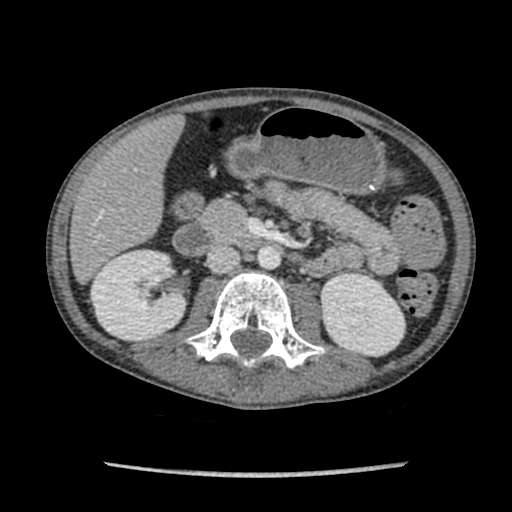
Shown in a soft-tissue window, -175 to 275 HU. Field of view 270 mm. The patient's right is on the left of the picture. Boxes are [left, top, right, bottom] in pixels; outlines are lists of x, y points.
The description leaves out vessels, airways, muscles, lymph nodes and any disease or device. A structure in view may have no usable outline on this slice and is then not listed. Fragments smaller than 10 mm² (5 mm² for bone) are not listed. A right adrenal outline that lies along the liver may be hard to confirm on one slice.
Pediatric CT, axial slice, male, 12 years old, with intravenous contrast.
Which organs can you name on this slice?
Liver, right kidney, large intestine, duodenum, pancreas, stomach, small intestine and left kidney.
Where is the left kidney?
Outline 344,273 362,274 375,280 401,309 405,322 404,334 390,352 381,356 364,355 342,347 328,333 321,310 321,290 329,279; about 15.1 cm² on this slice.
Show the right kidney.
Outline 142,248 158,249 171,256 173,275 167,286 170,290 178,288 183,291 185,309 180,320 169,330 148,339 125,340 101,327 91,303 90,289 95,275 108,262; about 18.9 cm² on this slice.
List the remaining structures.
- Liver: outline 175,113 182,115 183,126 165,163 162,208 155,231 110,257 85,284 79,283 71,264 70,223 82,185 98,160 116,142 147,122; about 29.7 cm² on this slice
- Large intestine: outline 185,189 192,189 199,192 203,196 205,204 203,209 197,216 190,219 181,220 172,214 170,207 176,195; outline 215,116 223,116 227,119 228,127 225,134 222,137 212,139 206,132 203,131 193,138 186,133 187,126 193,119 199,118 202,120 208,120; [388, 166, 405, 185]; outline 408,195 423,196 436,205 446,244 442,260 429,269 437,277 439,285 433,307 423,317 408,314 396,298 400,252 392,231 391,219 397,202; about 19.3 cm² on this slice
- Duodenum: outline 193,222 199,222 208,226 213,232 215,239 213,245 207,251 198,256 184,255 178,252 174,248 172,243 172,237 177,229 185,224; outline 249,240 264,240 274,243 290,252 303,256 306,259 306,261 301,266 294,265 275,247 267,244 258,246 253,251 253,258 251,260 246,260 243,257 240,249 241,246; about 5.1 cm² on this slice
- Pancreas: outline 216,199 228,199 237,202 247,212 249,237 237,245 219,243 216,239 214,229 199,219 208,204; about 4.7 cm² on this slice
- Stomach: outline 290,106 334,112 367,129 385,153 386,174 382,187 373,193 357,195 274,175 251,179 232,175 225,164 229,146 235,141 248,140 268,114; about 28.0 cm² on this slice
- Small intestine: outline 269,180 281,180 291,188 321,187 385,226 397,247 395,271 380,276 366,267 327,274 309,268 308,260 319,257 339,241 323,221 296,219 283,208 266,201 261,187; about 17.5 cm² on this slice
- Skeleton: outline 246,273 263,274 279,285 287,301 294,331 309,344 321,347 323,352 308,355 300,364 288,367 280,356 263,355 272,343 269,332 248,332 238,328 229,336 237,355 224,352 207,360 197,353 188,339 211,325 218,298 224,288 232,279
- Outer skin contour: outline 244,87 329,92 375,108 423,139 448,165 465,194 475,232 475,265 465,307 442,347 420,368 391,387 355,399 282,409 255,411 226,407 153,385 103,362 75,339 58,312 47,276 46,233 56,195 78,159 107,132 158,104 198,92